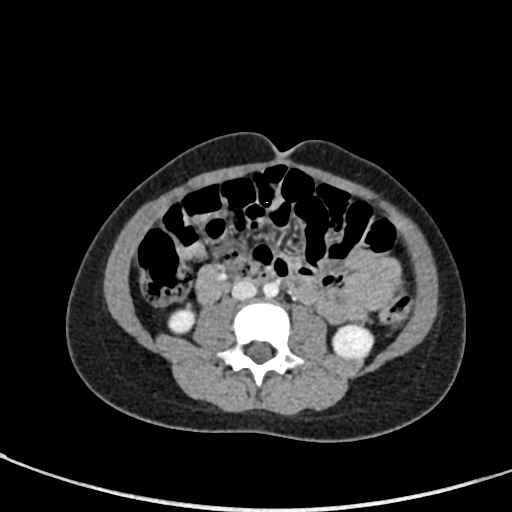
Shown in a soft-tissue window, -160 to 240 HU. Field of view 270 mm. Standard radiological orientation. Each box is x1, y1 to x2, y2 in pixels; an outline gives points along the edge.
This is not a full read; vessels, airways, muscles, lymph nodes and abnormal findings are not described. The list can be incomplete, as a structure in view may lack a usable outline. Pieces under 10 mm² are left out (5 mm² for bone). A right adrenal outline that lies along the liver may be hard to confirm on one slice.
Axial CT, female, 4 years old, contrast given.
Outlined structures:
Large bowel at outline [155, 226, 166, 232, 175, 241, 177, 250, 192, 268, 194, 276, 193, 285, 187, 297, 182, 302, 173, 302, 163, 308, 151, 305, 141, 294, 135, 262, 136, 250, 142, 236, 149, 228]; x1=378 y1=294 x2=412 y2=331. Small bowel at outline [272, 164, 288, 164, 328, 182, 372, 205, 395, 225, 397, 238, 392, 254, 401, 265, 403, 286, 366, 321, 332, 325, 291, 290, 283, 289, 279, 278, 260, 285, 240, 280, 215, 303, 206, 306, 199, 303, 195, 292, 199, 270, 212, 263, 218, 270, 219, 279, 224, 280, 228, 277, 226, 266, 212, 252, 212, 243, 207, 237, 203, 238, 203, 244, 208, 258, 188, 261, 177, 240, 161, 224, 162, 214, 173, 202, 196, 188] with a hole [291, 219, 301, 224, 304, 235, 304, 249, 297, 256, 283, 253, 269, 241, 258, 242, 247, 249, 230, 238, 226, 231, 230, 222, 238, 231, 259, 231, 267, 225, 287, 230] with a hole [329, 231, 340, 232, 341, 239, 329, 242, 325, 237]. Right kidney: x1=167 y1=308 x2=194 y2=336. Left kidney at x1=332 y1=325 x2=373 y2=359. The bone is at outline [257, 303, 278, 306, 286, 313, 289, 323, 287, 348, 292, 355, 302, 360, 301, 363, 287, 367, 283, 373, 274, 369, 267, 370, 259, 385, 248, 367, 235, 370, 223, 356, 219, 355, 227, 351, 231, 352, 237, 347, 238, 341, 234, 329, 235, 318, 244, 307] with a hole [252, 339, 270, 342, 277, 348, 277, 355, 261, 365, 254, 363, 239, 349, 241, 344]. Body surface (skin): outline [236, 132, 256, 133, 284, 148, 310, 140, 336, 144, 391, 174, 416, 197, 438, 225, 461, 278, 465, 300, 465, 345, 450, 388, 430, 411, 417, 420, 376, 437, 339, 442, 303, 441, 261, 433, 187, 431, 148, 423, 117, 410, 93, 393, 79, 376, 66, 341, 66, 311, 78, 268, 98, 230, 131, 191, 167, 162, 197, 144].